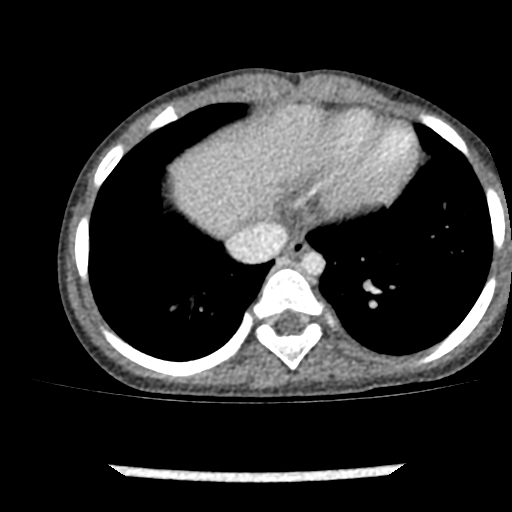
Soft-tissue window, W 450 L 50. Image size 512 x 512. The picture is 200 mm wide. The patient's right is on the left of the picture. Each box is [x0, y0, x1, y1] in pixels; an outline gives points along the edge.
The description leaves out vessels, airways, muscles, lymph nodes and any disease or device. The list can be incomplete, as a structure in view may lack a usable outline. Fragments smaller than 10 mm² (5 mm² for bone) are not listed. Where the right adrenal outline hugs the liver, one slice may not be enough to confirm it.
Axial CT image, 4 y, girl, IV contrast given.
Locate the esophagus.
At [287, 238, 307, 257].
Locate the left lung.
Outline 418,125 432,130 450,144 471,167 487,206 491,260 477,298 443,338 409,353 383,353 354,337 320,290 320,279 328,262 307,236 315,230 333,230 389,210 432,160 432,154 420,140 416,130 with a hole 366,277 384,290 375,310 366,308 371,296 361,288 361,281.
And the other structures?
- Right lung: outline 215,104 238,104 243,108 182,147 161,168 157,186 159,215 165,227 181,237 182,244 193,234 203,238 206,244 220,247 219,254 234,265 269,264 269,268 255,296 243,310 237,328 222,345 192,359 163,359 142,351 119,335 104,318 96,302 90,282 92,211 102,185 133,148 161,128 with a hole 203,291 208,294 198,297 192,318 188,321 189,309 183,305 185,299 192,293
- Liver: outline 290,105 316,106 323,108 326,115 283,181 272,214 229,237 213,236 176,203 169,181 171,165 211,136 247,119
- Spinal canal: [278, 310, 302, 333]
- Heart: outline 346,109 379,112 406,124 417,139 415,167 393,195 371,207 323,221 297,219 282,204 284,185 323,123 331,115
- Bones: [75, 218, 88, 277]; [94, 146, 122, 185]; outline 246,313 251,317 251,325 236,351 218,364 188,376 163,374 132,361 119,352 108,341 104,333 104,331 106,331 112,334 135,350 153,358 169,362 188,362 208,356 224,346 239,329; [149, 106, 176, 129]; [254, 269, 322, 318]; outline 263,324 268,324 274,333 280,337 300,335 310,324 317,324 320,328 321,334 319,339 292,369 259,340 256,330; outline 422,116 430,116 436,118 448,125 463,141 467,152 466,153 455,146 426,124 423,121; outline 491,279 493,279 495,282 491,299 483,315 474,328 448,352 430,361 422,361 433,353 460,325; [487, 189, 504, 247]
- Skin surface: outline 245,68 328,69 374,78 433,104 463,125 480,142 510,205 507,209 511,229 511,282 507,299 510,307 490,344 468,365 434,381 352,394 225,398 141,391 115,379 88,353 70,324 58,281 60,233 72,191 83,168 102,142 150,101 186,84